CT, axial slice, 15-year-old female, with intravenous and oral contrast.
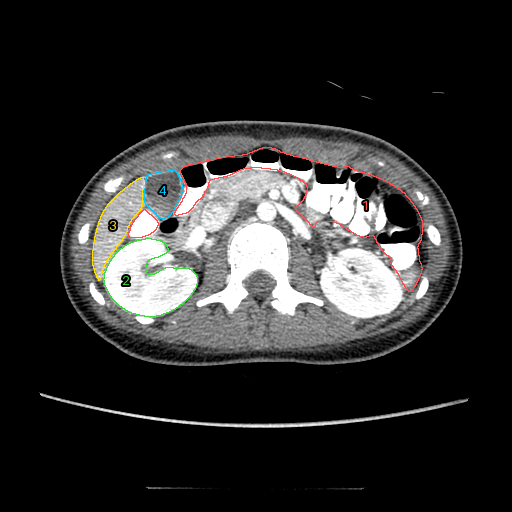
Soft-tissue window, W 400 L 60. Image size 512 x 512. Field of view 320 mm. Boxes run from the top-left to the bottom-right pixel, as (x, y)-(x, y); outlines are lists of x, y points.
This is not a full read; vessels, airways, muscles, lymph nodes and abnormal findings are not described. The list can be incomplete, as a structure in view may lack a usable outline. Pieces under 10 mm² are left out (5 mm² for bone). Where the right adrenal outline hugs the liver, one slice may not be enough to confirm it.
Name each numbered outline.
1: large intestine
2: right kidney
3: liver
4: gallbladder
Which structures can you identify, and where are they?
Liver at outline (140, 177) (143, 177) (144, 181) (142, 206) (129, 223) (124, 237) (106, 261) (101, 277) (98, 280) (92, 265) (92, 250) (100, 216) (107, 204) (120, 191). Right kidney: outline (145, 238) (160, 240) (168, 248) (166, 253) (147, 262) (145, 269) (148, 274) (165, 267) (173, 267) (189, 268) (197, 276) (195, 289) (182, 304) (156, 316) (131, 313) (119, 306) (109, 295) (103, 280) (106, 267) (114, 254) (124, 245). Large intestine at (128, 209)-(158, 237); outline (262, 147) (333, 166) (349, 166) (381, 178) (404, 192) (422, 220) (421, 240) (417, 247) (422, 269) (413, 289) (408, 291) (405, 288) (390, 263) (391, 259) (372, 235) (356, 235) (332, 221) (318, 221) (312, 227) (295, 209) (306, 193) (306, 185) (283, 171) (251, 167) (211, 179) (202, 197) (188, 212) (174, 214) (186, 192) (180, 173) (183, 166) (246, 154). Gallbladder at (144, 170)-(183, 218). The duodenum is at outline (201, 203) (201, 207) (192, 228) (179, 246) (171, 246) (167, 240) (154, 235) (159, 229) (161, 222) (173, 217) (187, 216). Pancreas: (212, 170)-(290, 199). The spinal canal is at (242, 270)-(275, 295). Left kidney: outline (351, 247) (373, 254) (397, 279) (402, 296) (391, 312) (372, 317) (358, 317) (342, 311) (322, 293) (320, 279) (326, 263) (342, 250). The bones are at (78, 224)-(88, 242); (90, 285)-(104, 303); (104, 178)-(121, 191); (137, 316)-(152, 323); outline (257, 224) (271, 226) (280, 232) (286, 245) (289, 284) (296, 291) (319, 299) (322, 302) (320, 305) (303, 301) (295, 307) (292, 314) (280, 312) (272, 304) (274, 299) (272, 292) (276, 281) (263, 269) (256, 269) (243, 279) (242, 284) (247, 294) (232, 311) (218, 301) (198, 305) (199, 300) (225, 288) (231, 272) (229, 252) (236, 242) (238, 232) (247, 225); (416, 279)-(427, 297); (418, 193)-(427, 202); (428, 226)-(439, 244). Skin surface: outline (221, 120) (273, 120) (348, 128) (385, 140) (413, 159) (447, 198) (457, 220) (462, 245) (457, 284) (449, 301) (430, 325) (390, 353) (344, 365) (288, 362) (207, 367) (163, 365) (131, 357) (93, 330) (72, 305) (60, 268) (62, 233) (77, 197) (107, 162) (139, 141) (178, 126).